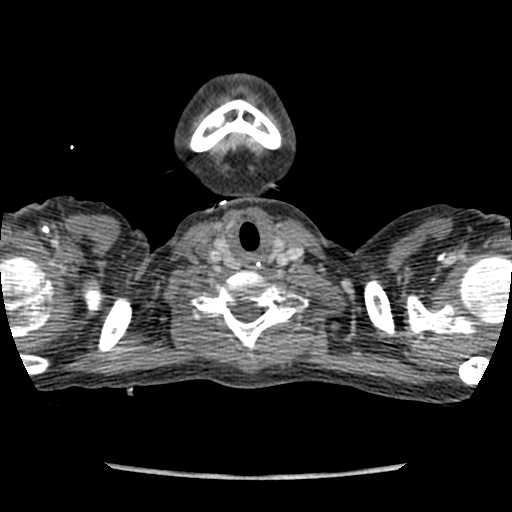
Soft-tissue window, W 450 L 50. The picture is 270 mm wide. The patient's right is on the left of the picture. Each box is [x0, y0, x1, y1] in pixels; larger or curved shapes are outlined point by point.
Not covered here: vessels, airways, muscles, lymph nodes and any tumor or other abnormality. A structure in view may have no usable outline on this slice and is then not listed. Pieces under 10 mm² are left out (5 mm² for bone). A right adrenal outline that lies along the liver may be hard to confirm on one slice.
Pediatric CT, axial slice, male, 12 years old, IV contrast given.
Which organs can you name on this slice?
Spinal canal and esophagus.
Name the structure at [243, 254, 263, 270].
Esophagus.
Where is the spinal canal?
Outline 241,302 252,302 257,305 260,311 259,315 255,319 249,321 244,321 238,318 235,314 235,307.
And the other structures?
- Bones: outline 14,258 23,258 33,262 51,286 49,298 37,306 42,314 48,314 43,324 35,329 28,330 25,335 17,336 13,334 8,319 3,291 3,273 1,271 1,265 4,261; [21, 355, 47, 373]; [86, 290, 100, 309]; outline 119,299 122,299 128,303 131,310 130,320 122,336 117,342 110,349 103,351 99,347 102,328 111,309 116,301; outline 234,100 247,102 275,126 280,135 278,147 274,149 267,148 255,140 252,141 250,135 237,132 227,133 215,145 203,151 195,151 191,147 192,136 201,122 212,112; outline 218,286 223,287 231,297 232,301 227,301 226,307 234,318 242,323 253,322 267,311 269,308 267,305 259,305 257,301 251,298 259,297 272,286 278,290 278,295 284,298 280,301 274,299 272,301 273,303 278,308 288,307 296,310 287,320 263,329 256,338 253,347 250,348 228,326 221,313 215,315 211,312 205,312 193,304 192,300 196,294 203,294 207,298 216,298 220,291; outline 244,271 253,272 257,274 261,278 261,281 258,281 254,284 247,283 241,286 230,288 227,280 236,273; outline 372,281 376,282 381,287 389,302 390,313 393,322 393,333 391,334 375,325 368,313 364,296 366,286 369,282; outline 410,296 414,296 428,311 432,313 441,310 446,305 450,306 453,309 453,313 451,315 448,314 446,317 453,319 462,317 466,321 472,322 470,327 474,331 470,333 454,331 438,333 432,329 423,329 417,333 414,332 409,322 410,318 407,307 407,301; outline 472,357 485,358 486,365 476,382 469,384 466,383 460,377 459,367; outline 492,257 501,257 510,262 510,271 508,273 509,290 504,313 502,320 493,323 484,321 473,313 464,303 460,291 462,279 468,269 480,260
- Skin surface: outline 228,73 255,75 266,81 279,96 291,120 296,147 278,193 332,240 355,246 397,217 432,205 470,208 510,221 510,303 485,369 465,398 450,405 435,405 309,381 257,388 187,380 133,389 47,390 32,379 1,302 1,218 36,202 72,197 105,204 123,215 151,241 165,240 210,198 207,189 176,154 176,125 195,92 209,80